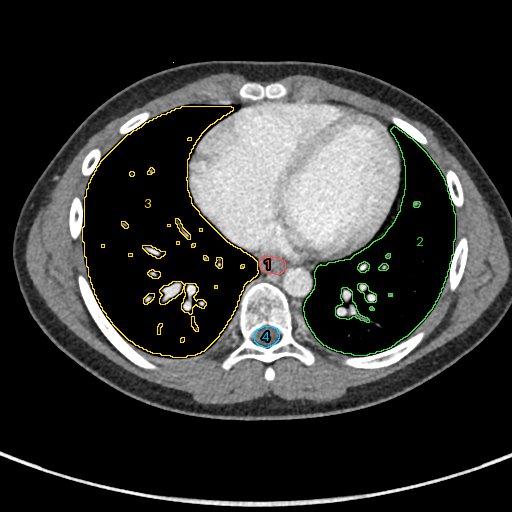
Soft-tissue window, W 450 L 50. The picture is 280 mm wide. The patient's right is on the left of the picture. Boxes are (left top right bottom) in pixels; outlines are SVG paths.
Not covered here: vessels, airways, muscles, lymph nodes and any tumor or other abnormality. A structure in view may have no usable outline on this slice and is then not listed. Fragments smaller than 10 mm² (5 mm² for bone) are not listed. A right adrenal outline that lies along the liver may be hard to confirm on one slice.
Axial CT, 13 y, boy, with contrast.
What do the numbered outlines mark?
1: esophagus
2: left lung
3: right lung
4: vertebral canal
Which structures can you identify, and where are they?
Vertebral canal at (253 326 279 347). Right lung at outline M181 106L233 107L232 111L211 124L193 146L187 160V189L199 213L228 242L257 261L258 273L244 285L231 318L204 351L186 357H172L135 345L106 316L88 276L82 227L86 189L100 161L127 134Z with a hole M176 218L190 235L189 239L179 230Z with a hole M143 245L165 253L157 258L149 254Z with a hole M173 281L184 285L182 291L161 304L159 290Z with a hole M186 283H194L198 288L194 299H202L206 303L203 308L195 304L190 314L181 308Z. Left lung at outline M393 126L427 153L445 180L455 213L453 254L441 292L425 318L391 347L367 355H353L323 345L308 326L303 306L314 288V271L318 265L349 259L367 247L385 233L400 210L405 166L398 143L390 131Z with a hole M364 261L369 267L361 272L357 267Z with a hole M359 283H364L376 295L374 302L365 299L364 293L357 288Z with a hole M343 287L352 292L358 313L368 322L355 316L347 319L335 314V308L343 302L340 297Z. The heart is at outline M261 102L347 106L372 117L387 130L399 157L398 186L382 223L361 247L345 255L322 260H291L253 252L229 239L197 205L190 189L189 168L199 142L235 112Z. The esophagus is at (259 255 285 274). The bone is at (69 198 82 237); outline M81 276L86 281L101 312L115 331L135 352L154 367L146 368L134 363L107 338L96 323L84 301L80 291L78 280Z; (82 149 100 175); (120 113 148 133); outline M261 283H267L277 288L285 297L290 317V335L297 344L313 356L311 364L308 365L293 355H284L268 362L245 357L227 369L223 367L231 354L246 339L240 324L244 296L253 286Z with a hole M266 322L277 327L283 333L280 342L268 349L256 346L249 339L251 333Z; (240 84 285 99); (265 368 274 380); outline M419 333H422L423 335L418 343L404 356L389 365L378 368H361L354 367L346 362L347 360L352 358H362L385 352L407 341Z; (393 118 426 143); (446 171 463 205); (450 239 467 289). Body surface (skin): outline M206 60H301L340 66L388 82L434 110L461 137L510 205V313L468 353L414 389L363 409L307 419L236 421L167 411L121 393L61 351L34 320L16 277L12 248L22 207L62 145L101 104L147 76L174 66Z.